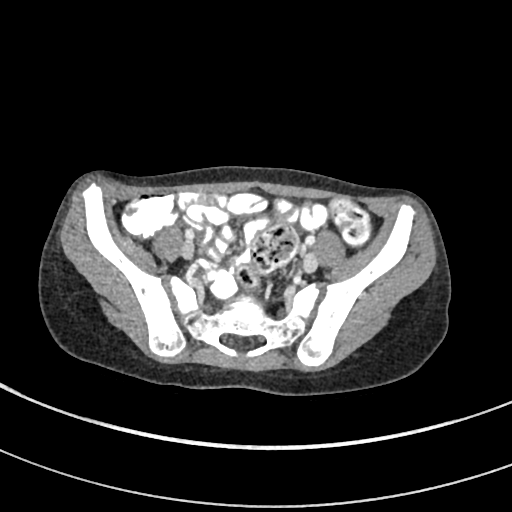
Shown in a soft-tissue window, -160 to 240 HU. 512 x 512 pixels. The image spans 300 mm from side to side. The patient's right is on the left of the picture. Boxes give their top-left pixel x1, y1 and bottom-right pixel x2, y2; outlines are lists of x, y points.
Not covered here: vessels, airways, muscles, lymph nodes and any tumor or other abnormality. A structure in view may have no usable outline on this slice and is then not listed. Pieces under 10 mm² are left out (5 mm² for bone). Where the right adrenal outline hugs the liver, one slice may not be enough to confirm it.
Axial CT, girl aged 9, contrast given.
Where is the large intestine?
At x1=120 y1=191 x2=179 y2=240; x1=250 y1=221 x2=299 y2=274; x1=328 y1=197 x2=371 y2=247; about 19.3 cm² on this slice.
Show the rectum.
At x1=235 y1=264 x2=261 y2=291; about 2.0 cm² on this slice.
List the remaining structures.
Small intestine: outline [182, 191, 216, 195, 257, 194, 268, 199, 267, 210, 272, 209, 276, 197, 294, 204, 301, 204, 307, 198, 323, 204, 329, 220, 308, 234, 303, 234, 286, 219, 264, 227, 250, 241, 249, 262, 239, 263, 233, 269, 237, 292, 229, 298, 219, 298, 207, 288, 200, 274, 196, 232, 181, 223, 176, 196]; about 26.3 cm² on this slice
Skeleton: outline [92, 185, 101, 192, 107, 229, 118, 249, 139, 269, 156, 277, 167, 295, 171, 312, 183, 338, 183, 346, 173, 355, 160, 355, 151, 349, 148, 325, 130, 282, 100, 253, 90, 239, 86, 226, 84, 192]; x1=171 y1=278 x2=196 y2=313; outline [309, 285, 316, 288, 317, 296, 313, 307, 302, 319, 303, 327, 294, 329, 280, 345, 258, 355, 253, 355, 251, 352, 266, 343, 266, 339, 261, 334, 223, 333, 219, 337, 219, 342, 233, 351, 230, 355, 196, 337, 191, 331, 195, 324, 203, 323, 208, 316, 225, 312, 234, 303, 244, 298, 257, 305, 267, 318, 274, 321, 282, 320, 290, 312, 296, 294]; outline [403, 206, 408, 206, 413, 216, 409, 238, 401, 258, 369, 283, 356, 298, 337, 332, 329, 355, 317, 365, 303, 363, 298, 356, 298, 350, 314, 323, 318, 307, 328, 287, 357, 274, 380, 252]
Outer skin contour: outline [215, 166, 302, 170, 365, 186, 406, 190, 419, 197, 439, 228, 451, 281, 447, 330, 431, 356, 411, 374, 380, 387, 329, 395, 283, 396, 240, 387, 185, 389, 147, 383, 91, 365, 62, 350, 48, 331, 40, 311, 38, 270, 48, 232, 71, 185, 81, 176, 95, 171, 153, 176]